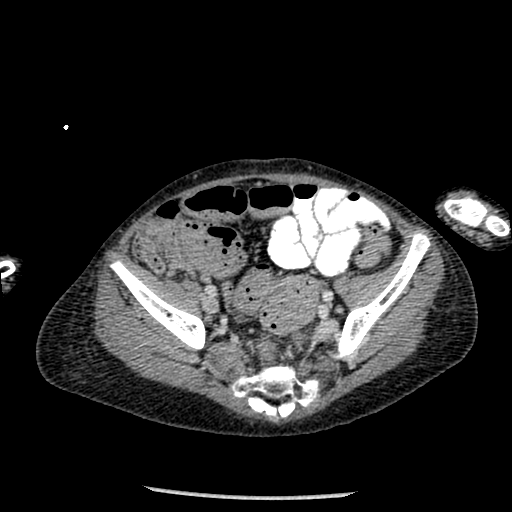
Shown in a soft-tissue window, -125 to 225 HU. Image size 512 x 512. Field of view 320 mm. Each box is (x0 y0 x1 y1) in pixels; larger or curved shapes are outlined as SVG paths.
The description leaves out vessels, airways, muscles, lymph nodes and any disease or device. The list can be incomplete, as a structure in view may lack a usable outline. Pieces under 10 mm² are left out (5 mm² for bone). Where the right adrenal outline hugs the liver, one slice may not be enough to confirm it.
Transverse CT slice, male aged 12, with intravenous and oral contrast.
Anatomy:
Small intestine: outline M150 213H152L157 218L167 235L175 254L177 261V271L173 277L167 275L170 264L159 249L154 235L147 232L142 225L143 219Z; outline M293 183L327 185L358 192L386 215L392 227L387 229L378 221L361 223L357 227L359 243L342 275L329 277L311 266L281 267L268 254V237L272 222L288 216L293 210Z
Large intestine: outline M140 227L144 234L150 236L153 239L159 253L166 263V270L161 274H156L145 262L134 257L131 253L134 234Z; outline M277 183H286L291 189L293 204L288 210L262 219L244 217L227 224L245 238L243 249L251 263L266 261L270 265L267 269L276 276L299 273L315 278L320 301L314 318L285 335L265 331L256 321L239 322L232 318L226 310L220 282L213 278L205 283L200 280L198 271L183 268L167 229L154 212L160 204L202 187L228 184L252 188Z; (355 223 391 268)
Rectum: (258 339 275 361); (292 330 307 348)
Bones: (1 260 15 277); outline M118 261L160 299L201 320L205 331L204 344L201 348L197 349L189 346L150 314L111 267L112 264Z; outline M280 366L292 370L301 383L304 384L312 380L317 382L315 395L306 405L297 401L294 404V408L287 415H269L264 410L256 411L242 397L235 395L233 386L241 378L259 376L268 368Z with a hole M259 391L274 398L287 394L289 399L283 404L272 406L255 395Z; outline M416 234L425 236L428 239L429 245L408 282L396 298L378 316L358 346L350 354L340 357L338 349L339 339L349 313L356 308L369 304L387 287L402 266Z; (444 198 486 225); (486 216 508 235)
Skin surface: (0 252 21 286); outline M280 157L310 160L344 172L381 190L431 222L436 219L437 199L454 187L477 190L504 209L510 217L511 229L507 247L488 250L455 235L450 236L471 279L477 305L475 338L461 360L375 413L323 431L281 437L223 435L157 423L60 389L43 376L36 360V341L44 319L128 216L166 185L199 168L227 160Z